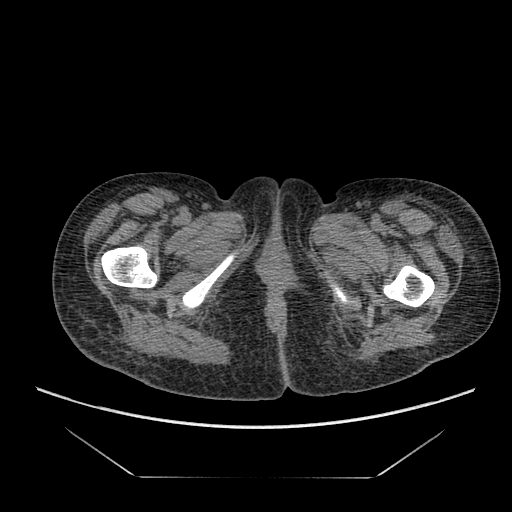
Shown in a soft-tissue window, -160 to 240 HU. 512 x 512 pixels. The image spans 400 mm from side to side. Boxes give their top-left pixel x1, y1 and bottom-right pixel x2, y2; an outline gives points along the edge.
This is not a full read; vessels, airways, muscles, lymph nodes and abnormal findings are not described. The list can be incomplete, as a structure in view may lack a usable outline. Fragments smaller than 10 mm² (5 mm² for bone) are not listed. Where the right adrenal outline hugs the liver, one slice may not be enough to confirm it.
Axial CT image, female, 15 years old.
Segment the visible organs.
Right proximal femur: x1=101 y1=247 x2=156 y2=287
Left proximal femur: x1=384 y1=266 x2=434 y2=306
Other bones: outline [228, 257, 231, 258, 229, 264, 209, 287, 201, 302, 193, 307, 187, 306, 183, 301, 184, 295, 204, 280]; x1=337 y1=291 x2=344 y2=299
Outer skin contour: outline [145, 172, 192, 176, 203, 180, 223, 196, 258, 177, 299, 179, 311, 185, 325, 199, 333, 197, 352, 182, 374, 178, 409, 178, 443, 186, 473, 208, 489, 235, 499, 270, 499, 300, 495, 315, 485, 332, 460, 352, 407, 379, 358, 393, 312, 396, 288, 391, 265, 401, 225, 401, 177, 395, 145, 385, 93, 361, 74, 344, 60, 322, 52, 290, 56, 247, 76, 206, 92, 190, 109, 180]